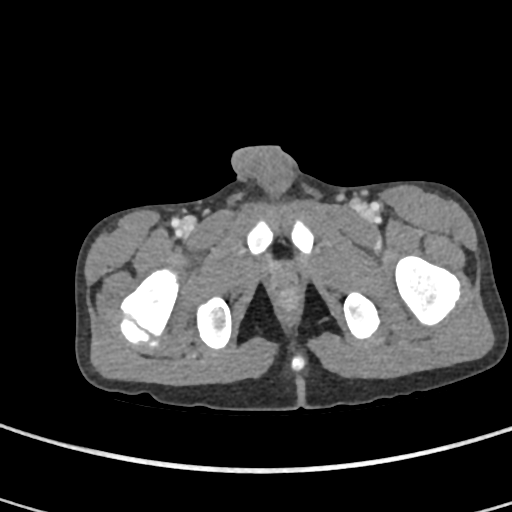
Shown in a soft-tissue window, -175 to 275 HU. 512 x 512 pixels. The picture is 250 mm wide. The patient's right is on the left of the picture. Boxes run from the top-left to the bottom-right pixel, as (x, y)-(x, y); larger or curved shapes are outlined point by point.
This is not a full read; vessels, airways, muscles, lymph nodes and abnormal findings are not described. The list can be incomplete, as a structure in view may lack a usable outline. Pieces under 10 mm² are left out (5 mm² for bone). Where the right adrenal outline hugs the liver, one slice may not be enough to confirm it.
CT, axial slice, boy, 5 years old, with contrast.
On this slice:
[{"structure": "upper right femur", "location": ["outline (161, 269) (174, 271) (178, 279) (178, 291) (169, 317) (155, 345) (143, 346) (132, 343) (121, 328) (120, 307) (123, 301) (149, 275)"]},
{"structure": "prostate gland", "location": ["(274, 264)-(299, 286)"]},
{"structure": "rectum", "location": ["(276, 286)-(299, 310)"]},
{"structure": "upper left femur", "location": ["outline (406, 256) (419, 257) (432, 265) (443, 268) (460, 283) (459, 296) (455, 305) (434, 324) (422, 322) (398, 291) (395, 269) (397, 263)"]},
{"structure": "remaining bones", "location": ["(197, 297)-(231, 348)", "(247, 221)-(272, 254)", "(291, 221)-(313, 253)", "(292, 358)-(302, 368)", "(343, 292)-(379, 338)"]},
{"structure": "body surface (skin)", "location": ["outline (250, 146) (278, 148) (306, 172) (331, 184) (355, 187) (398, 180) (423, 180) (455, 191) (471, 207) (485, 235) (497, 290) (510, 314) (510, 349) (488, 369) (448, 385) (359, 405) (325, 409) (224, 411) (200, 406) (182, 407) (140, 395) (114, 393) (91, 383) (80, 368) (74, 341) (76, 264) (90, 231) (105, 218) (123, 210) (150, 204) (183, 203) (215, 192) (228, 181) (235, 156)"]}]